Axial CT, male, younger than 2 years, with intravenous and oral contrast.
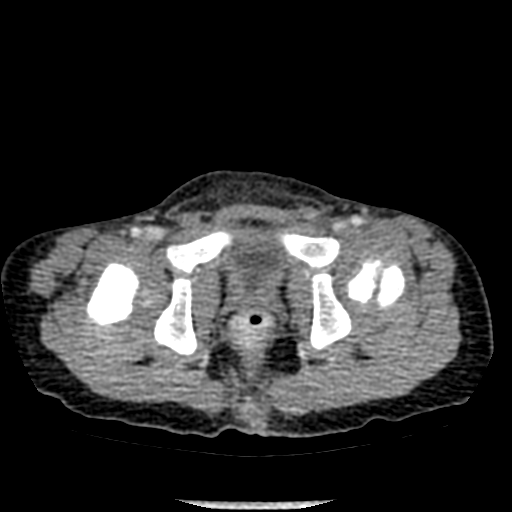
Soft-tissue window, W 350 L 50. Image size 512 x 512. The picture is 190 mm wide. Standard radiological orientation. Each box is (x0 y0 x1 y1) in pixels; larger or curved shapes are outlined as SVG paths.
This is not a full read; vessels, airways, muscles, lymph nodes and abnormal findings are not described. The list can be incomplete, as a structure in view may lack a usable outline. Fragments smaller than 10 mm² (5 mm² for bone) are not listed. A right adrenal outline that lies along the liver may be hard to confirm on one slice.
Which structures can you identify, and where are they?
- Urinary bladder: outline M245 240L270 241L280 248L283 271L281 282L276 289L268 292L250 293L235 291L227 285L226 262L228 253L235 244Z
- Rectum: outline M245 309H261L271 314L273 318L271 334L263 349L259 371L255 376H250L248 374L239 349L230 341L227 333V321L229 317L233 313Z
- Right proximal femur: outline M112 263L119 264L130 270L136 279V286L130 299V313L121 319L106 323L98 321L89 313L88 304L104 270Z
- Left femoral head: outline M364 262H375L376 272L371 297L367 301L359 302L349 298L348 281L357 274Z; outline M389 266H395L401 271L403 276V288L396 299L390 304L383 307L378 302V292L383 274Z
- Other bones: outline M180 278L189 280L190 282L191 299L189 308L191 327L196 346L189 354L180 353L160 343L154 335L157 320L169 307L172 301L173 284L175 280Z; outline M218 232H223L227 235V242L211 259L197 263L191 271L187 272L175 266L168 257L169 248L188 244L210 234Z; outline M292 234L309 238H331L338 243V252L329 263L320 267L311 266L303 259L298 258L292 254L288 249L285 243V237Z; outline M322 273L329 275L331 278L330 285L333 295L348 315L350 330L344 336L318 349L312 345L310 338L314 317L312 279L315 275Z
- Skin surface: outline M220 170H257L290 176L347 198L419 216L450 233L475 264L491 315V350L471 391L459 402L436 411L304 439L235 433L195 437L145 429L80 415L45 393L30 375L1 308V303H4L1 258L31 236L135 212L197 176Z